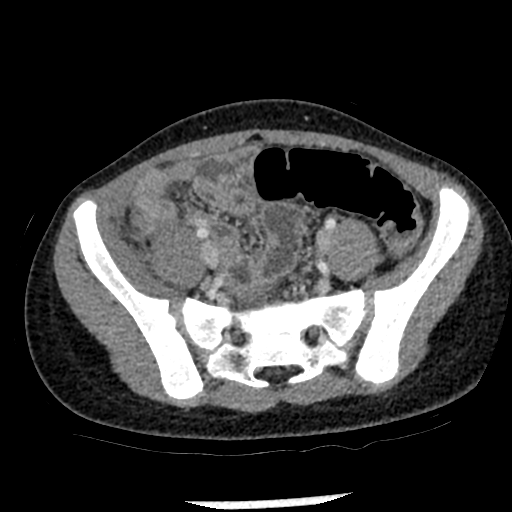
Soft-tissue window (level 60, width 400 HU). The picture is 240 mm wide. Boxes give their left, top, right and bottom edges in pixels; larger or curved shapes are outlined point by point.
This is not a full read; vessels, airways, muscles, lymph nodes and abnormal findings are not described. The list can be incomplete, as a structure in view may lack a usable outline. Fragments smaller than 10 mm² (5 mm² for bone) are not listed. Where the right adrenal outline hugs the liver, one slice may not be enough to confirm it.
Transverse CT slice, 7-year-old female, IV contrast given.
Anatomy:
| Label | Position |
|---|---|
| Small intestine | outline (251, 143) (257, 145) (248, 160) (249, 182) (255, 197) (260, 202) (293, 202) (299, 205) (307, 217) (307, 233) (294, 271) (260, 303) (246, 306) (237, 303) (222, 283) (220, 260) (208, 226) (215, 218) (233, 224) (240, 231) (245, 249) (254, 254) (260, 249) (260, 241) (245, 218) (205, 203) (186, 180) (176, 181) (168, 189) (171, 200) (179, 209) (180, 220) (162, 227) (150, 241) (141, 241) (133, 234) (127, 210) (134, 184) (147, 170) (173, 166) (183, 160) (226, 152) |
| Large intestine | outline (267, 145) (330, 148) (364, 154) (379, 161) (395, 172) (417, 198) (424, 222) (418, 243) (406, 256) (393, 259) (387, 254) (374, 226) (365, 218) (315, 209) (298, 198) (259, 199) (252, 184) (250, 163) (254, 153) |
| Bones | outline (86, 201) (94, 204) (101, 240) (125, 279) (136, 291) (167, 302) (168, 312) (175, 320) (175, 329) (185, 342) (202, 383) (201, 389) (191, 397) (179, 399) (167, 393) (156, 358) (134, 318) (88, 265) (74, 219) (75, 211); outline (353, 290) (363, 293) (364, 314) (353, 334) (340, 348) (345, 354) (344, 359) (327, 364) (317, 375) (297, 382) (292, 379) (303, 369) (296, 363) (259, 366) (253, 375) (265, 383) (261, 387) (212, 374) (207, 365) (212, 352) (192, 339) (182, 312) (187, 299) (225, 308) (232, 317) (221, 330) (220, 344) (242, 349) (250, 342) (251, 335) (243, 328) (238, 315) with a hole (311, 326) (320, 330) (314, 347) (303, 340) (303, 333); outline (444, 188) (453, 190) (467, 205) (465, 231) (455, 251) (418, 300) (405, 325) (395, 374) (380, 383) (370, 381) (358, 373) (356, 365) (372, 324) (374, 294) (403, 283) (425, 257) (438, 224) (440, 192) |
| Skin surface | outline (266, 98) (312, 102) (350, 114) (453, 165) (490, 199) (510, 226) (510, 301) (478, 379) (462, 396) (428, 413) (376, 427) (309, 437) (253, 441) (162, 438) (107, 427) (73, 413) (54, 397) (36, 370) (23, 319) (30, 266) (56, 210) (82, 181) (166, 126) (223, 104) |